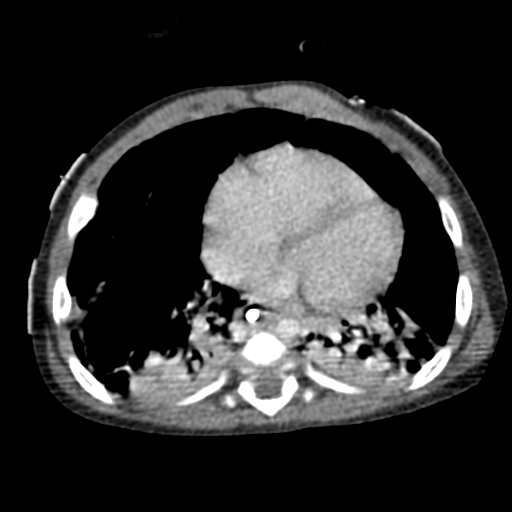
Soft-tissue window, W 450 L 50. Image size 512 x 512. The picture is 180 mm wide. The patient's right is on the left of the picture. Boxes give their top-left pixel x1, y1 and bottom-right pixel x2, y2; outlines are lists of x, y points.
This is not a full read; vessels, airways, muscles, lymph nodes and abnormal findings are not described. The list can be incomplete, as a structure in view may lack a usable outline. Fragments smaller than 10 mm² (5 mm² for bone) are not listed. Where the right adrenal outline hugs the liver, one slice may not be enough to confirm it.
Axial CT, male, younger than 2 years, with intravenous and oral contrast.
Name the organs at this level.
Right lung, heart, esophagus, spinal canal and left lung.
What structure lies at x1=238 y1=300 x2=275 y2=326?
Esophagus.
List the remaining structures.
Right lung: outline [251, 109, 279, 111, 281, 139, 261, 149, 237, 153, 216, 175, 209, 188, 202, 206, 199, 249, 199, 260, 207, 277, 201, 289, 171, 313, 174, 317, 181, 317, 187, 326, 184, 340, 164, 351, 150, 349, 135, 367, 126, 363, 115, 368, 114, 372, 124, 373, 126, 385, 122, 390, 108, 386, 96, 375, 93, 365, 82, 360, 74, 346, 72, 335, 80, 328, 83, 311, 68, 285, 76, 240, 96, 214, 102, 182, 129, 150, 163, 132, 190, 122]; x1=222 y1=288 x2=235 y2=308; 35.9 cm²
Heart: outline [280, 146, 320, 152, 341, 162, 397, 212, 403, 227, 399, 260, 388, 282, 366, 301, 339, 310, 297, 309, 233, 287, 208, 269, 203, 256, 203, 232, 208, 202, 216, 183, 236, 162]; 31.7 cm²
Spinal canal: x1=255 y1=370 x2=281 y2=394
Left lung: outline [284, 113, 295, 114, 305, 121, 321, 120, 347, 126, 367, 134, 398, 156, 430, 193, 451, 242, 457, 269, 453, 318, 442, 343, 435, 341, 424, 325, 404, 309, 396, 306, 392, 311, 383, 303, 396, 278, 404, 248, 405, 228, 400, 211, 333, 154, 284, 138]; x1=420 y1=341 x2=430 y2=354; 15.1 cm²
Bones: x1=52 y1=276 x2=71 y2=322; x1=68 y1=195 x2=96 y2=238; outline [71, 356, 74, 357, 103, 386, 111, 398, 111, 403, 105, 402, 95, 397, 81, 385, 76, 379, 70, 367, 69, 359]; outline [222, 373, 225, 375, 224, 382, 216, 390, 196, 401, 186, 404, 179, 403, 184, 399, 192, 396, 202, 388, 217, 381]; x1=226 y1=396 x2=233 y2=405; outline [283, 376, 293, 376, 297, 384, 297, 388, 289, 400, 272, 415, 269, 415, 258, 409, 238, 392, 240, 384, 243, 381, 248, 381, 252, 384, 253, 391, 258, 399, 265, 400, 278, 398, 282, 395, 282, 386, 284, 382]; outline [253, 330, 256, 333, 261, 331, 274, 335, 285, 346, 285, 351, 277, 359, 267, 365, 257, 365, 248, 360, 242, 355, 242, 351, 247, 341, 252, 337]; outline [308, 365, 314, 371, 319, 372, 338, 382, 351, 386, 357, 389, 358, 391, 347, 393, 337, 391, 330, 387, 321, 385, 307, 373]; x1=410 y1=347 x2=450 y2=389; x1=440 y1=199 x2=461 y2=246; x1=456 y1=276 x2=472 y2=325
Skin surface: outline [278, 80, 320, 82, 348, 96, 394, 108, 438, 142, 481, 216, 505, 287, 503, 319, 479, 379, 457, 395, 409, 413, 364, 423, 281, 433, 164, 435, 105, 425, 72, 412, 44, 382, 27, 323, 30, 274, 42, 242, 50, 204, 64, 179, 81, 156, 107, 132, 156, 100, 191, 88]